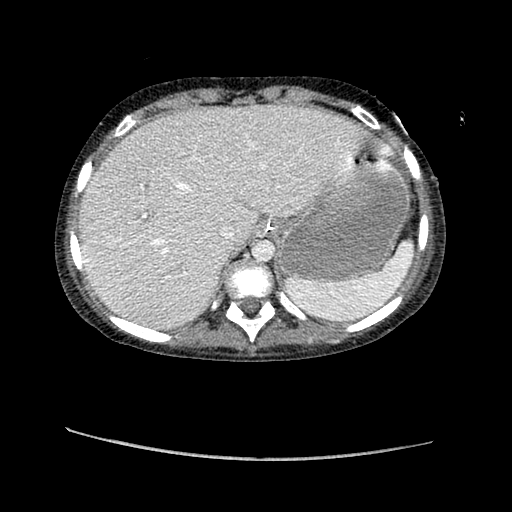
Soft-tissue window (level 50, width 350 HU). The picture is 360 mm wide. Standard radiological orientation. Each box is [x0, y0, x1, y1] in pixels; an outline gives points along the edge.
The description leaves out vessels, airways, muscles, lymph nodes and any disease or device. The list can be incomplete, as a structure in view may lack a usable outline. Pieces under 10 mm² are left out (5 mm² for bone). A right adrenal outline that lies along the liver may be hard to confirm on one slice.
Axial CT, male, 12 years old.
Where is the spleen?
Outline 407,238 412,241 413,257 402,282 381,306 363,317 347,322 320,319 300,308 286,292 285,281 288,277 331,283 377,272.
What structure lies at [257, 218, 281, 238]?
Esophagus.
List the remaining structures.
Liver: outline 256,104 295,105 332,112 375,134 383,143 356,149 299,213 292,216 262,215 250,235 227,257 209,305 186,325 157,330 114,312 92,288 79,239 80,201 100,162 125,135 151,120 191,108
Spinal canal: [241, 297, 259, 312]
Stomach: outline 360,151 375,153 392,164 409,191 405,219 389,255 378,268 342,279 314,280 286,275 278,262 284,236
Bones: [70, 236, 82, 267]; [78, 163, 91, 190]; outline 113,318 127,320 145,328 165,334 168,336 168,339 164,341 151,341 139,337 116,325 112,320; [116, 117, 134, 135]; outline 233,303 242,312 243,317 249,320 257,318 260,315 262,307 266,303 269,303 273,308 273,314 257,331 254,338 250,339 247,332 239,324 229,319 226,315 230,305; [235, 270, 265, 295]; outline 282,294 302,313 302,317 297,316 284,306 280,300; outline 397,298 399,299 399,303 397,306 382,319 356,331 350,331 348,329 351,325 361,321; outline 358,106 376,121 377,127 372,127 354,113 353,109; outline 406,150 411,153 417,163 419,169 419,176 417,177 415,177 412,174 406,163 404,158 404,152; [419, 217, 427, 247]
Skin surface: outline 194,76 332,78 368,92 398,117 435,175 445,219 445,249 439,275 428,298 411,316 374,341 330,355 285,361 216,361 162,355 119,343 77,313 62,287 54,255 56,219 72,165 98,123 124,98 154,84